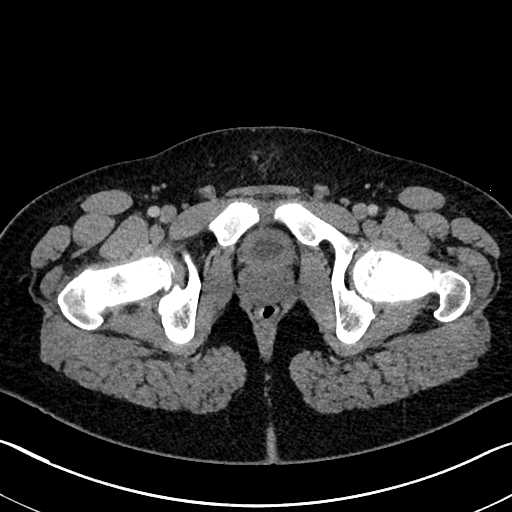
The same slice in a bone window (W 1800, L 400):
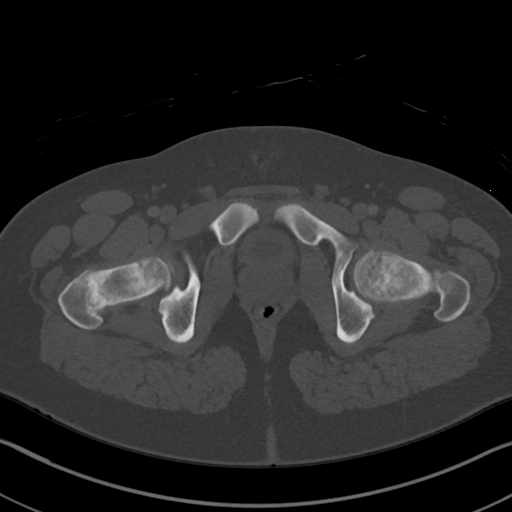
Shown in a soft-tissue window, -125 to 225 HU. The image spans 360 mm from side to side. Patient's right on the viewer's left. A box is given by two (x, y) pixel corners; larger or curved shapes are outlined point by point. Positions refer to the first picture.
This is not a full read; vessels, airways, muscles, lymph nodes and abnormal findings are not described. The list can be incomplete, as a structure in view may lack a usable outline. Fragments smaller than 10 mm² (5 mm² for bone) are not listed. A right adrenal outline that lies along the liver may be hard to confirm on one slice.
Pediatric CT, axial slice, male aged 13, contrast given.
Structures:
[{"structure": "right proximal femur", "location": ["outline (142, 256) (164, 257) (173, 264) (176, 273) (166, 292) (159, 290) (149, 297) (109, 307) (100, 313) (103, 323) (93, 330) (77, 327) (62, 314) (57, 297) (82, 270) (116, 266)"]},
{"structure": "urinary bladder", "location": ["(237, 227)-(295, 267)"]},
{"structure": "prostate", "location": ["(245, 268)-(293, 304)"]},
{"structure": "rectum", "location": ["(254, 304)-(279, 329)"]},
{"structure": "left proximal femur", "location": ["outline (382, 249) (415, 260) (431, 272) (434, 269) (450, 269) (464, 277) (470, 285) (470, 301) (465, 311) (449, 322) (436, 319) (433, 313) (439, 307) (440, 300) (439, 295) (432, 291) (419, 299) (395, 303) (377, 303) (363, 298) (353, 284) (352, 268) (364, 252)"]},
{"structure": "other bones", "location": ["outline (186, 256) (195, 268) (200, 288) (195, 311) (193, 335) (184, 343) (176, 343) (167, 336) (158, 308) (160, 300) (175, 286) (178, 286) (182, 290) (187, 286) (190, 274)", "(210, 202)-(258, 245)", "outline (292, 203) (299, 204) (332, 226) (354, 249) (343, 273) (343, 284) (348, 291) (352, 290) (371, 305) (374, 316) (362, 335) (353, 343) (342, 341) (336, 334) (336, 308) (331, 283) (336, 249) (325, 238) (316, 245) (303, 243) (282, 219) (275, 216) (280, 206)"]},
{"structure": "skin surface", "location": ["outline (244, 126) (291, 126) (339, 136) (378, 152) (451, 174) (484, 191) (510, 211) (511, 398) (445, 429) (389, 449) (305, 465) (235, 467) (178, 461) (118, 447) (80, 433) (0, 392) (1, 228) (44, 192) (86, 172) (145, 158) (206, 132)"]}]